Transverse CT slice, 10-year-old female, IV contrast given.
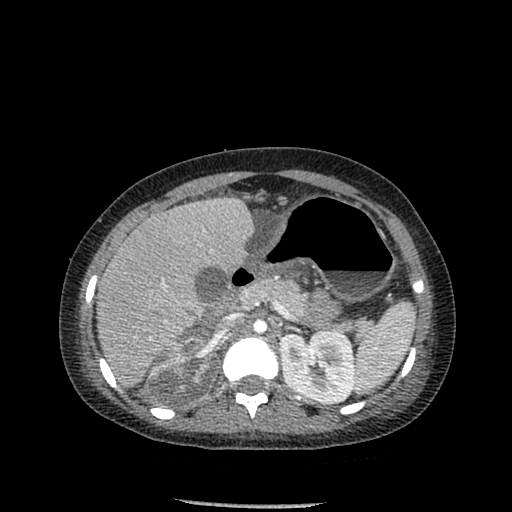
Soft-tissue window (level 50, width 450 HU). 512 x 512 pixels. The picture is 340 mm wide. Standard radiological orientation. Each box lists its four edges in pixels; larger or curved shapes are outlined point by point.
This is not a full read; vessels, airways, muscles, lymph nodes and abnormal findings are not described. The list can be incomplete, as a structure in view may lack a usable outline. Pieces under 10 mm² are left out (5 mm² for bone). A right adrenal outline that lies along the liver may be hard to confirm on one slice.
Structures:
- Spinal canal: left=238, top=375, right=264, bottom=394
- Liver: outline (216, 198) (238, 198) (249, 211) (253, 231) (244, 244) (246, 259) (230, 271) (217, 262) (204, 262) (193, 271) (189, 288) (204, 314) (163, 346) (137, 383) (125, 386) (113, 372) (98, 332) (97, 297) (102, 274) (122, 242) (144, 221) (171, 208)
- Gallbladder: left=192, top=264, right=228, bottom=305
- Spleen: outline (402, 301) (409, 301) (414, 309) (414, 328) (407, 351) (387, 380) (373, 389) (358, 392) (355, 390) (358, 348) (386, 311)
- Stomach: outline (317, 195) (332, 196) (363, 209) (392, 252) (394, 268) (391, 277) (373, 295) (356, 301) (338, 297) (308, 261) (301, 260) (268, 270) (258, 267) (258, 259) (276, 239) (288, 212) (296, 204)
- Pancreas: outline (271, 278) (284, 278) (292, 280) (303, 290) (307, 298) (307, 312) (304, 317) (293, 317) (282, 305) (270, 299) (258, 301) (250, 305) (246, 305) (243, 302) (242, 297) (251, 286) (257, 282); outline (354, 320) (372, 320) (373, 323) (370, 328) (360, 337) (356, 337) (352, 330) (341, 331) (324, 327) (325, 324) (329, 325)
- Duodenum: outline (239, 266) (246, 266) (254, 270) (256, 273) (255, 280) (253, 283) (240, 291) (225, 307) (222, 308) (219, 306) (219, 304) (226, 298) (230, 287) (231, 276)
- Small intestine: left=303, top=286, right=341, bottom=324
- Left adrenal gland: left=284, top=325, right=300, bottom=332
- Right kidney: outline (193, 327) (208, 332) (219, 358) (219, 367) (210, 390) (198, 403) (184, 409) (171, 409) (147, 402) (142, 395) (142, 389) (154, 362) (175, 338)
- Left kidney: outline (324, 331) (343, 334) (349, 341) (353, 356) (353, 388) (344, 400) (331, 404) (314, 401) (286, 384) (280, 351) (280, 340) (286, 334) (296, 334) (307, 344) (314, 334)
- Skeleton: left=86, top=276, right=96, bottom=301; outline (101, 359) (103, 359) (106, 362) (113, 374) (115, 379) (114, 387) (107, 381) (102, 374) (100, 369); left=151, top=407, right=173, bottom=419; left=223, top=337, right=278, bottom=382; outline (260, 392) (263, 392) (266, 395) (267, 401) (259, 404) (254, 415) (251, 416) (247, 408) (243, 404) (238, 403) (236, 401) (236, 395) (238, 393) (244, 393) (248, 396) (253, 396); left=341, top=402, right=363, bottom=413; left=401, top=348, right=415, bottom=375; left=413, top=280, right=423, bottom=292
- Outer skin contour: outline (266, 146) (312, 148) (349, 158) (384, 176) (410, 201) (443, 257) (455, 306) (453, 352) (434, 398) (414, 420) (392, 433) (360, 443) (321, 449) (205, 449) (174, 445) (135, 433) (98, 414) (72, 385) (62, 360) (58, 335) (64, 278) (79, 242) (105, 209) (142, 178) (197, 156)